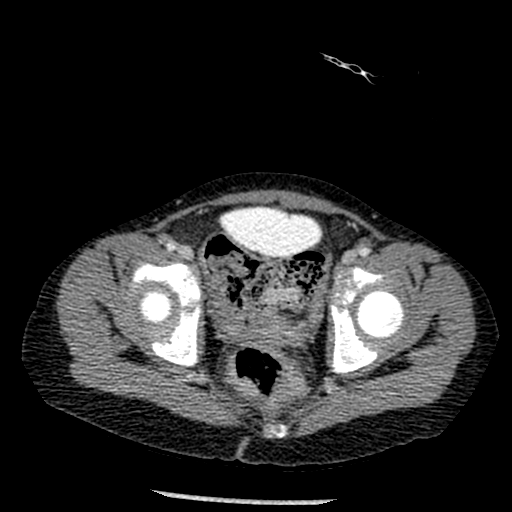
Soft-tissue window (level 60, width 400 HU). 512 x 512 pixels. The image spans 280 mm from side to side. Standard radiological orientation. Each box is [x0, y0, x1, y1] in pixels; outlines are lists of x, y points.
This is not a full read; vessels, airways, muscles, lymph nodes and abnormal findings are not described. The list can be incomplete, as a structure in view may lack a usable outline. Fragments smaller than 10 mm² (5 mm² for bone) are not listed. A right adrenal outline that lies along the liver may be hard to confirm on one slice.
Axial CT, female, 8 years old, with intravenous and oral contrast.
Anatomy:
[{"structure": "small intestine", "location": ["outline 247,207 265,207 305,214 314,219 321,235 312,244 288,255 255,252 238,242 221,225 221,220 226,214"]},
{"structure": "large intestine", "location": ["outline 214,232 225,234 249,252 265,258 299,254 312,246 323,246 328,250 331,269 325,303 313,339 306,348 285,351 262,343 225,343 220,340 208,316 197,260 202,243"]},
{"structure": "rectum", "location": ["outline 248,344 266,348 284,359 296,380 292,395 277,402 262,401 252,397 231,378 228,369 230,355 237,346"]},
{"structure": "right femoral head", "location": ["outline 150,294 160,294 165,297 168,302 169,308 167,313 163,318 158,321 153,321 146,318 141,310 141,302 143,298"]},
{"structure": "left femoral head", "location": ["outline 377,292 385,292 391,295 397,300 401,308 401,319 399,324 391,333 384,336 375,335 366,331 363,328 359,318 359,310 364,299 370,294"]},
{"structure": "other bones", "location": ["outline 173,263 179,263 187,266 189,273 187,272 185,274 186,277 184,278 184,280 185,281 193,277 197,283 196,284 199,288 200,295 198,299 191,298 188,302 190,305 187,304 183,306 181,304 178,293 174,291 171,285 166,281 147,279 145,277 139,281 134,280 136,272 146,264 156,267 164,267", "outline 197,307 199,309 199,314 197,319 195,342 196,360 193,364 179,364 157,355 152,347 152,344 156,342 162,345 166,343 170,344 171,342 169,339 175,327 180,322 180,315 184,311 183,314 185,316 191,316", "outline 332,306 334,306 340,314 347,310 355,330 355,335 358,337 357,338 363,342 363,345 369,351 377,354 371,362 347,372 337,372 333,370 334,367 332,364 334,362 335,324 332,315", "[343, 291, 355, 303]", "[353, 267, 380, 288]"]},
{"structure": "skin surface", "location": ["outline 247,172 299,174 338,186 439,246 478,281 495,317 495,343 471,393 438,433 342,463 304,467 252,465 193,458 141,445 68,415 43,397 24,362 22,336 40,290 54,268 82,244 114,226 196,186"]}]